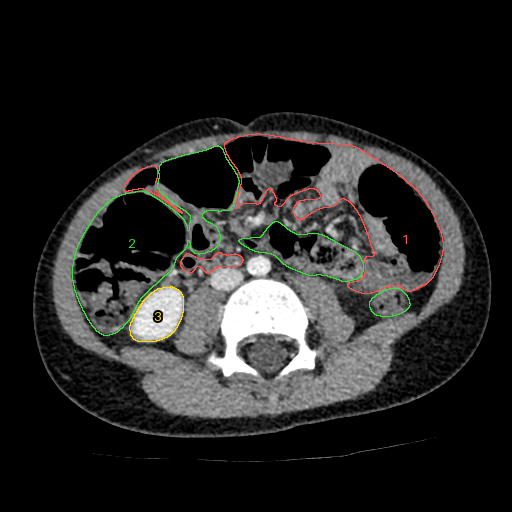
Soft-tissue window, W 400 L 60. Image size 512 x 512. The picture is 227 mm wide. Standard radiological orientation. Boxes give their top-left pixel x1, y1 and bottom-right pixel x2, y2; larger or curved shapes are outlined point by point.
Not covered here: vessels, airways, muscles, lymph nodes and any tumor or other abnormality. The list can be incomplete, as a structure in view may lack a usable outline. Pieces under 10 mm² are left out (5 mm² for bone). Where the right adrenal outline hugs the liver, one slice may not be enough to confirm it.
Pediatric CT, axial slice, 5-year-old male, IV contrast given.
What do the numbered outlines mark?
1: small bowel
2: large bowel
3: right kidney
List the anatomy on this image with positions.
[{"structure": "large bowel", "location": ["outline [217, 145, 223, 149, 239, 180, 229, 210, 207, 210, 202, 214, 217, 227, 219, 244, 211, 251, 198, 254, 191, 250, 188, 240, 171, 270, 140, 299, 123, 327, 109, 335, 99, 333, 82, 310, 72, 280, 76, 248, 91, 220, 112, 198, 144, 191, 177, 212, 188, 230, 190, 216, 157, 188, 159, 165, 165, 160]", "outline [274, 221, 280, 222, 297, 234, 322, 234, 355, 251, 363, 262, 361, 275, 349, 281, 320, 274, 308, 275, 286, 266, 270, 253, 254, 251, 238, 241, 241, 238, 259, 237]", "x1=369 y1=288 x2=410 y2=316"], "area": "area 41.5 cm²"},
{"structure": "small bowel", "location": ["outline [151, 165, 155, 165, 157, 168, 155, 189, 160, 195, 179, 209, 182, 213, 157, 195, 146, 189, 139, 188, 128, 191, 123, 190, 125, 183, 135, 172]", "x1=180 y1=252 x2=243 y2=273", "outline [256, 133, 307, 142, 352, 145, 404, 178, 426, 201, 441, 232, 443, 250, 433, 277, 411, 291, 397, 285, 371, 293, 349, 288, 349, 282, 364, 275, 364, 258, 374, 252, 360, 216, 343, 198, 335, 205, 317, 209, 300, 220, 295, 217, 293, 207, 299, 200, 318, 198, 320, 195, 313, 188, 291, 195, 281, 206, 274, 204, 276, 198, 269, 188, 260, 203, 243, 203, 235, 208, 241, 178, 226, 154, 224, 143, 238, 136]"], "area": "area 36.1 cm²"},
{"structure": "right kidney", "location": ["x1=129 y1=286 x2=183 y2=341"], "area": "area 4.4 cm²"},
{"structure": "bone", "location": ["outline [259, 279, 286, 285, 304, 308, 307, 325, 303, 339, 307, 347, 315, 352, 314, 366, 311, 369, 298, 368, 281, 375, 298, 354, 300, 344, 294, 337, 269, 331, 247, 335, 236, 343, 236, 355, 255, 374, 234, 371, 226, 376, 221, 367, 210, 361, 212, 356, 222, 359, 226, 354, 226, 338, 221, 328, 224, 307, 239, 288]"]},
{"structure": "body surface (skin)", "location": ["outline [282, 112, 322, 116, 381, 136, 428, 162, 461, 195, 481, 232, 490, 272, 489, 313, 472, 355, 442, 385, 409, 402, 372, 413, 260, 435, 216, 438, 151, 435, 113, 425, 78, 406, 49, 375, 34, 332, 36, 271, 48, 237, 62, 214, 97, 176, 166, 130, 204, 118, 244, 122]"]}]